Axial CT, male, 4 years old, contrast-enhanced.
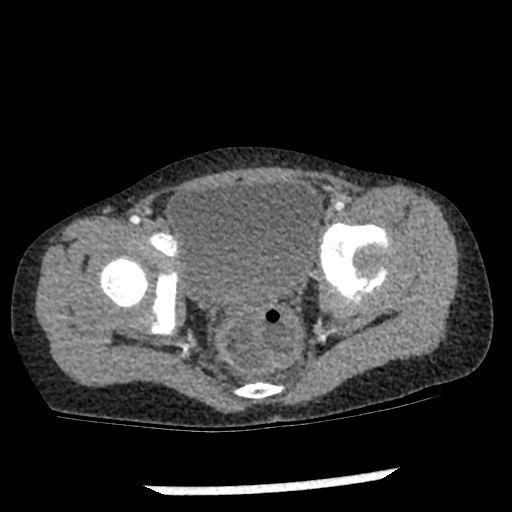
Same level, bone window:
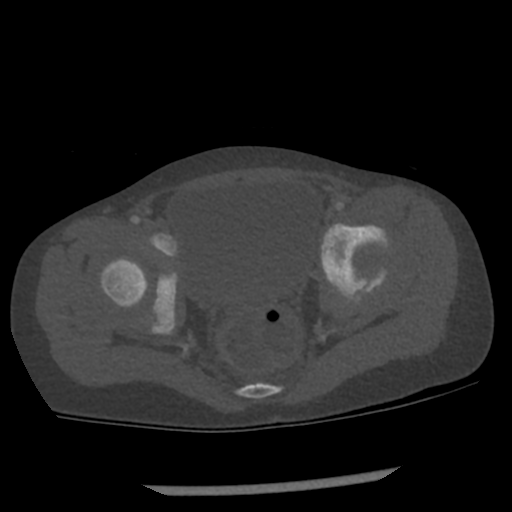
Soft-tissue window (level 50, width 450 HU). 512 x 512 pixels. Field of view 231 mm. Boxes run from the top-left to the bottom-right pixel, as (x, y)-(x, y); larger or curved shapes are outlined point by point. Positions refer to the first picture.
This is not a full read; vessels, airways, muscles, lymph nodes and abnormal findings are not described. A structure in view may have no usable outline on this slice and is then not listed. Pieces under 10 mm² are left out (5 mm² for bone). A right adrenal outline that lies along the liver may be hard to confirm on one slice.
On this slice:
- Right femoral head: (101, 259)-(146, 306); 3.4 cm²
- Urinary bladder: outline (272, 181) (303, 182) (311, 186) (319, 197) (313, 252) (306, 279) (293, 289) (250, 299) (214, 304) (196, 302) (186, 289) (179, 237) (168, 218) (170, 200) (177, 194) (192, 190); 31.1 cm²
- Rectum: outline (267, 300) (281, 302) (296, 313) (304, 334) (303, 350) (299, 359) (284, 371) (267, 376) (246, 375) (231, 368) (219, 355) (216, 329) (232, 308); 11.2 cm²
- Other bones: (150, 233)-(176, 256); (152, 272)-(177, 333); (236, 382)-(282, 398); outline (337, 223) (350, 226) (374, 225) (383, 229) (387, 238) (385, 247) (373, 242) (357, 248) (353, 253) (352, 265) (358, 278) (365, 278) (369, 281) (382, 269) (386, 272) (382, 282) (370, 292) (358, 290) (356, 293) (360, 298) (357, 301) (349, 300) (328, 281) (321, 264) (323, 237) (328, 229)
- Skin surface: outline (244, 146) (292, 150) (404, 178) (430, 188) (454, 205) (477, 243) (491, 295) (492, 332) (482, 360) (470, 373) (455, 381) (385, 403) (294, 423) (230, 428) (170, 427) (84, 417) (56, 409) (30, 374) (12, 328) (14, 279) (29, 246) (61, 220) (160, 168) (202, 152)